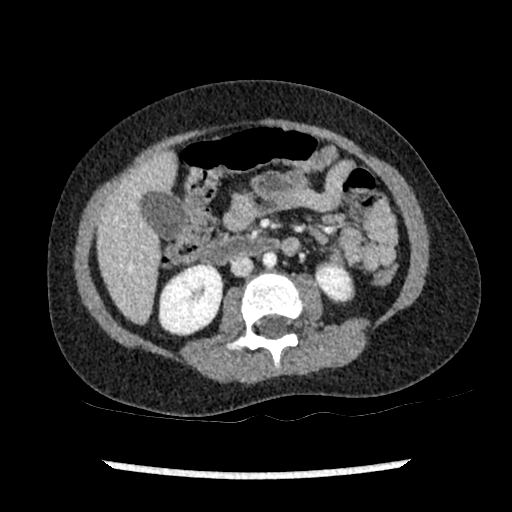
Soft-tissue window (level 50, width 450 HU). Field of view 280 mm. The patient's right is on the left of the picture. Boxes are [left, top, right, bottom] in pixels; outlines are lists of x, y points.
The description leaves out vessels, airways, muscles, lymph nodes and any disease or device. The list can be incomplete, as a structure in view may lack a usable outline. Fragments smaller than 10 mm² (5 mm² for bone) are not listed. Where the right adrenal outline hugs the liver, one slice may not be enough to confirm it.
Pediatric CT, axial slice, male aged 4, IV contrast given.
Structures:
Liver: outline 163,151 173,152 176,158 171,188 148,187 137,200 139,217 159,241 151,312 145,322 138,324 120,310 105,284 97,255 97,224 104,202 113,189 138,165
Gallbladder: [139, 188, 186, 239]
Duodenum: [199, 236, 279, 264]
Small bowel: outline 345,158 352,158 370,170 389,198 398,230 395,259 389,265 364,274 329,258 330,247 349,217 342,207 323,212 293,207 259,217 238,232 230,232 224,227 222,216 230,202 230,186 245,194 250,189 249,180 258,174 297,169 308,175 312,188 320,193 329,169; [281, 237, 300, 255]
Large bowel: outline 253,125 275,125 309,132 335,146 339,155 332,165 321,171 270,163 241,173 223,175 209,207 218,222 209,239 191,264 164,268 161,264 163,248 182,235 188,221 184,202 188,168 181,157 182,149 192,141; outline 394,262 397,262 398,266 391,281 386,286 377,286 370,283 370,279 377,271 387,268
Right kidney: outline 199,264 215,268 221,277 222,295 219,307 210,322 203,328 187,335 177,336 168,332 160,323 160,295 172,277
Left kidney: [315, 261, 353, 302]
Bone: outline 263,274 276,274 287,278 296,289 301,302 301,310 294,318 278,313 268,313 258,318 250,327 254,334 266,339 276,340 287,334 295,335 297,343 281,350 277,365 271,352 265,347 259,346 251,349 246,345 238,348 228,346 246,334 247,327 241,311 242,299 247,285
Body surface (skin): outline 246,79 278,80 320,88 372,111 417,152 457,215 479,268 477,317 460,349 440,368 413,385 373,397 286,396 213,416 174,418 130,407 100,394 75,372 62,353 50,318 47,255 54,213 75,166 104,133 140,108 195,86